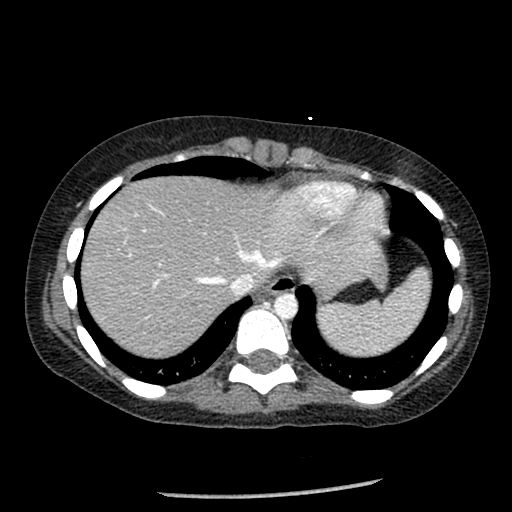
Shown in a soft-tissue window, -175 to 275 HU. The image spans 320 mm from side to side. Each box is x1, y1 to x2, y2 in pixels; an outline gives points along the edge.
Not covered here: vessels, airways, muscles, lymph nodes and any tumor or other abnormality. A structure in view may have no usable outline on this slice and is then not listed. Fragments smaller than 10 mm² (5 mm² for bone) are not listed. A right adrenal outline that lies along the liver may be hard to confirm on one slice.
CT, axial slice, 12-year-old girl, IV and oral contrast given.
On this slice:
Vertebral canal at outline [261, 348, 271, 350, 279, 354, 282, 360, 280, 365, 273, 371, 264, 374, 257, 374, 246, 365, 245, 357, 247, 354]. The right lung is at outline [246, 299, 249, 303, 242, 309, 233, 335, 222, 351, 203, 370, 194, 375, 188, 376, 177, 370, 175, 379, 169, 383, 146, 381, 131, 375, 114, 363, 102, 352, 86, 328, 79, 308, 81, 300, 95, 325, 120, 350, 141, 360, 164, 361, 176, 358, 189, 350, 226, 310]; outline [206, 156, 239, 158, 254, 164, 266, 173, 262, 175, 240, 174, 229, 177, 215, 177, 213, 175, 202, 175, 197, 173, 168, 173, 143, 176, 146, 171, 156, 166, 163, 164, 176, 164, 193, 158]. Left lung at outline [389, 186, 415, 197, 436, 220, 443, 252, 451, 269, 451, 288, 443, 330, 417, 365, 390, 385, 358, 388, 326, 372, 321, 363, 319, 367, 314, 366, 295, 345, 292, 325, 300, 310, 296, 292, 302, 286, 309, 289, 313, 295, 313, 322, 317, 334, 323, 344, 341, 358, 360, 361, 381, 358, 410, 339, 430, 307, 434, 268, 428, 254, 416, 240, 392, 227, 393, 200, 387, 189]. Heart at outline [319, 179, 345, 181, 381, 194, 385, 201, 387, 217, 387, 233, 384, 240, 378, 241, 358, 229, 338, 225, 312, 215, 289, 219, 285, 213, 283, 192, 295, 184]. The esophagus is at outline [287, 274, 295, 275, 300, 279, 300, 282, 292, 291, 279, 293, 275, 295, 267, 295, 264, 292, 264, 288, 269, 281, 276, 277]. The liver is at outline [157, 177, 198, 177, 239, 185, 277, 184, 284, 200, 283, 214, 288, 221, 312, 217, 374, 240, 387, 258, 386, 288, 381, 290, 367, 277, 324, 299, 305, 278, 282, 269, 264, 281, 259, 293, 253, 295, 252, 275, 244, 273, 229, 285, 234, 299, 186, 347, 164, 357, 146, 357, 129, 351, 113, 341, 90, 313, 82, 291, 81, 261, 90, 230, 109, 200, 133, 182]. Spleen at outline [418, 266, 428, 268, 431, 288, 420, 321, 403, 341, 385, 352, 366, 357, 345, 355, 326, 342, 316, 317, 319, 305, 330, 301, 360, 304, 374, 298, 382, 303]. Bone: outline [65, 275, 70, 276, 75, 284, 76, 302, 73, 308, 71, 308, 67, 304, 63, 294, 62, 282]; outline [76, 228, 81, 228, 83, 230, 83, 239, 77, 256, 73, 261, 69, 261, 66, 253, 67, 243, 71, 234]; outline [78, 326, 84, 328, 94, 342, 104, 363, 103, 366, 100, 365, 83, 346, 77, 334]; outline [117, 177, 121, 177, 121, 183, 103, 201, 93, 209, 90, 209, 89, 203, 97, 191, 108, 182]; outline [126, 378, 134, 379, 147, 384, 160, 386, 164, 389, 165, 392, 163, 395, 155, 398, 147, 398, 140, 396, 130, 390, 123, 383, 122, 381]; outline [236, 364, 241, 364, 248, 368, 250, 371, 260, 374, 267, 374, 276, 370, 282, 364, 288, 364, 295, 374, 296, 379, 293, 381, 276, 384, 263, 394, 249, 384, 238, 381, 231, 381, 229, 379, 229, 374]; outline [262, 308, 273, 314, 284, 328, 288, 349, 281, 356, 267, 348, 258, 348, 247, 354, 242, 354, 237, 350, 238, 330, 242, 318, 248, 312]; outline [363, 390, 389, 390, 392, 394, 389, 398, 382, 402, 367, 404, 359, 402, 352, 397, 352, 394, 354, 392]; outline [417, 191, 424, 193, 437, 204, 442, 212, 442, 218, 440, 219, 435, 216, 423, 204, 416, 195]; outline [443, 337, 445, 337, 446, 339, 446, 346, 442, 352, 428, 367, 417, 374, 416, 372, 422, 365, 426, 356, 434, 345]; outline [448, 238, 455, 244, 459, 252, 460, 260, 456, 266, 454, 266, 451, 263, 444, 248, 444, 243]; outline [456, 285, 459, 285, 461, 287, 462, 300, 457, 311, 453, 313, 449, 307, 448, 302, 450, 293]. The body surface (skin) is at outline [197, 115, 237, 116, 366, 132, 421, 156, 458, 188, 473, 210, 485, 241, 490, 275, 489, 301, 481, 336, 469, 366, 456, 386, 435, 407, 408, 421, 379, 427, 314, 425, 238, 429, 173, 425, 142, 419, 118, 409, 60, 376, 40, 358, 26, 326, 24, 289, 30, 246, 50, 196, 85, 154, 111, 136, 154, 120].